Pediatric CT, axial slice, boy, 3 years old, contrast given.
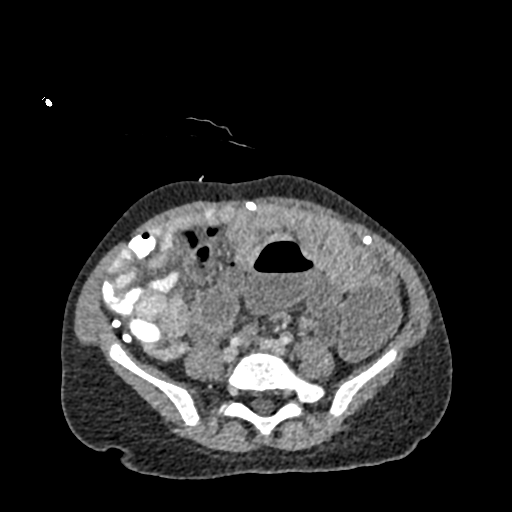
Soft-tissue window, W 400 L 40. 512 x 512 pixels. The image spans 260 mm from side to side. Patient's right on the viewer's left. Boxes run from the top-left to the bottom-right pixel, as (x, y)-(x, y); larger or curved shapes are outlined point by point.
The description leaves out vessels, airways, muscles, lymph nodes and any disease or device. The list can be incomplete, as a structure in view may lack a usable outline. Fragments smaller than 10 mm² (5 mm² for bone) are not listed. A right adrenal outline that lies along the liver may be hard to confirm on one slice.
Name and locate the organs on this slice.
Small intestine: outline (238, 201) (284, 205) (363, 231) (378, 245) (394, 268) (401, 293) (379, 282) (347, 292) (332, 282) (299, 303) (264, 316) (251, 314) (241, 298) (231, 330) (236, 331) (254, 321) (260, 323) (259, 333) (246, 346) (236, 336) (229, 336) (217, 344) (196, 343) (186, 336) (165, 342) (154, 323) (130, 315) (125, 321) (125, 328) (133, 338) (129, 344) (112, 325) (101, 300) (106, 276) (125, 244) (139, 232) (187, 210); outline (304, 310) (307, 310) (311, 314) (319, 317) (327, 316) (339, 310) (337, 337) (331, 349) (327, 348) (314, 335) (306, 333) (299, 328) (298, 318); about 74.4 cm² on this slice
Large intestine: outline (131, 317) (136, 317) (151, 323) (157, 330) (160, 340) (166, 344) (175, 342) (186, 343) (187, 352) (184, 355) (169, 361) (157, 361) (152, 359) (127, 329) (126, 323); outline (330, 284) (348, 294) (365, 286) (381, 284) (393, 289) (401, 298) (402, 320) (399, 328) (381, 349) (363, 361) (347, 363) (338, 353) (339, 308) (324, 315) (317, 315) (306, 306) (309, 297); about 16.0 cm² on this slice
Skeleton: outline (114, 344) (117, 344) (129, 359) (147, 374) (185, 390) (191, 398) (193, 407) (198, 416) (196, 423) (194, 425) (188, 425) (176, 405) (158, 386) (113, 359) (110, 356) (110, 349); outline (232, 403) (240, 403) (260, 417) (271, 417) (275, 415) (284, 406) (290, 403) (295, 404) (300, 409) (300, 412) (297, 415) (287, 417) (279, 421) (269, 431) (269, 433) (265, 434) (262, 433) (251, 421) (236, 415) (227, 415) (224, 411); outline (259, 353) (279, 358) (297, 378) (320, 388) (323, 392) (322, 395) (313, 401) (302, 401) (295, 389) (277, 387) (262, 390) (242, 389) (232, 385) (229, 379) (238, 364) (245, 357); outline (391, 350) (395, 351) (395, 357) (393, 360) (364, 382) (357, 389) (351, 397) (345, 409) (340, 414) (335, 415) (331, 413) (330, 410) (334, 398) (340, 387) (344, 383) (365, 372)
Outer skin contour: outline (273, 175) (299, 176) (333, 190) (381, 224) (416, 258) (437, 298) (451, 352) (451, 391) (439, 422) (403, 457) (370, 466) (324, 472) (174, 479) (141, 473) (117, 455) (86, 445) (71, 430) (62, 408) (61, 335) (68, 296) (90, 254) (131, 205) (161, 186) (189, 180) (237, 182)